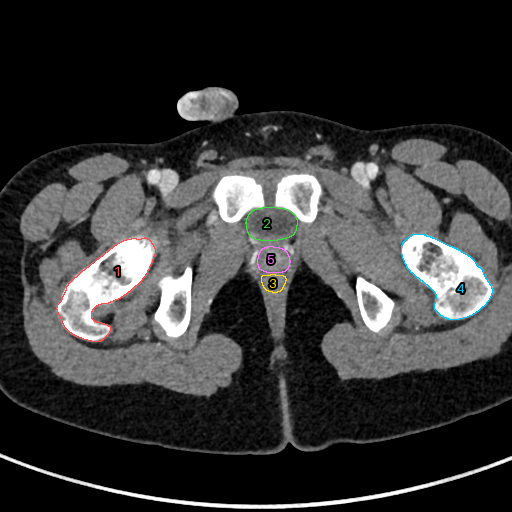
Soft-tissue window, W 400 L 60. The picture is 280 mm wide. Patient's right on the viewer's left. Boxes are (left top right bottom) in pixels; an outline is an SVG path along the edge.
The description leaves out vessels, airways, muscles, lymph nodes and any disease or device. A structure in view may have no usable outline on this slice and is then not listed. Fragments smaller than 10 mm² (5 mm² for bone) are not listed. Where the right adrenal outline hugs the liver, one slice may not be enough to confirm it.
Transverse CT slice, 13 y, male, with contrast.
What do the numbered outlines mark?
1: right proximal femur
2: urinary bladder
3: rectum
4: left proximal femur
5: prostate
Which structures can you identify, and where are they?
[{"structure": "right proximal femur", "location": ["outline M144 237L155 248L145 276L126 294L97 305L91 312L95 321L110 326L109 333L100 341H91L69 332L56 309L68 283L117 243Z"], "area": "15.5 cm²"},
{"structure": "urinary bladder", "location": ["(245 207 297 240)"], "area": "4.5 cm²"},
{"structure": "prostate", "location": ["(257 246 290 272)"], "area": "2.3 cm²"},
{"structure": "rectum", "location": ["(261 274 286 292)"], "area": "1.2 cm²"},
{"structure": "left proximal femur", "location": ["outline M412 234L430 236L470 256L482 269L491 285L492 293L486 304L472 315L459 319H448L440 315L434 309L435 293L410 272L402 258V242Z"], "area": "14.3 cm²"},
{"structure": "other bones", "location": ["(154 268 191 337)", "(214 175 263 222)", "(276 174 320 222)", "(356 277 393 331)"]},
{"structure": "skin surface", "location": ["outline M213 87L230 92L245 110L255 113L291 110L362 129H390L433 122L456 124L478 130L510 147V404L442 429L377 443L341 445L321 451L288 449L265 457H212L131 445L77 431L39 417L1 395V184L31 160L66 146L92 142L149 143L170 138L185 124L180 112L181 100L190 92Z"]}]